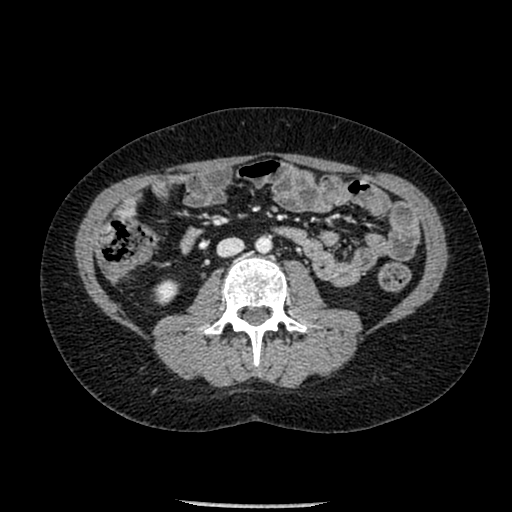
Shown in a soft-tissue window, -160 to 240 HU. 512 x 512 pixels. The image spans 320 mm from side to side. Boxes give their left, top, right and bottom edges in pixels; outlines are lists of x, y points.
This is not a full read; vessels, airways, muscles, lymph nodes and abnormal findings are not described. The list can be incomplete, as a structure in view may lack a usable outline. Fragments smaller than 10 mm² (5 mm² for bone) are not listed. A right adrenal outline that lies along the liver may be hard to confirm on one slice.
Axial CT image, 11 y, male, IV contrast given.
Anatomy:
Large bowel: outline (116, 212) (129, 214) (147, 225) (157, 236) (158, 243) (155, 254) (148, 263) (134, 269) (114, 283) (102, 273) (96, 260) (94, 245) (100, 228); outline (390, 261) (396, 261) (404, 264) (411, 271) (411, 277) (407, 283) (396, 290) (385, 290) (380, 286) (378, 281) (378, 271) (380, 266) (383, 263); area 15.6 cm². Small bowel at outline (138, 192) (141, 192) (141, 197) (136, 209) (133, 212) (127, 213) (120, 211) (116, 208) (116, 206) (119, 203); outline (263, 159) (283, 160) (317, 175) (357, 178) (382, 189) (391, 200) (402, 200) (415, 213) (420, 227) (413, 256) (407, 260) (381, 256) (357, 282) (335, 286) (316, 275) (298, 245) (274, 233) (272, 228) (296, 227) (313, 239) (322, 232) (333, 231) (339, 236) (331, 248) (334, 261) (352, 263) (353, 253) (365, 246) (364, 236) (367, 233) (386, 236) (389, 221) (385, 217) (374, 217) (354, 203) (336, 205) (325, 212) (294, 213) (272, 200) (269, 184) (256, 187) (241, 179) (227, 184) (224, 201) (203, 206) (184, 205) (184, 191) (180, 188) (171, 187) (163, 195) (152, 188) (152, 184) (162, 180) (224, 170); outline (188, 228) (198, 228) (202, 231) (188, 252) (184, 254) (181, 250) (180, 244) (182, 237); area 49.3 cm². The right kidney is at outline (165, 280) (172, 280) (177, 286) (177, 292) (168, 302) (161, 303) (155, 298) (154, 290) (158, 284); area 1.7 cm². Bone at outline (252, 258) (262, 259) (277, 266) (283, 274) (286, 286) (283, 312) (287, 317) (305, 326) (304, 331) (290, 330) (284, 322) (279, 321) (277, 329) (265, 330) (261, 337) (257, 364) (254, 363) (251, 338) (245, 330) (236, 331) (228, 321) (219, 333) (205, 332) (222, 317) (226, 310) (223, 289) (230, 270) (238, 262) with a hole (250, 303) (257, 306) (268, 305) (273, 310) (272, 316) (261, 325) (250, 325) (236, 315) (238, 308). The body surface (skin) is at outline (251, 106) (311, 109) (383, 132) (432, 165) (466, 206) (487, 266) (487, 322) (467, 369) (445, 393) (425, 407) (375, 427) (344, 433) (316, 433) (260, 422) (210, 431) (171, 431) (142, 425) (103, 405) (81, 385) (60, 355) (44, 317) (40, 266) (48, 229) (67, 194) (100, 161) (140, 136) (216, 110).